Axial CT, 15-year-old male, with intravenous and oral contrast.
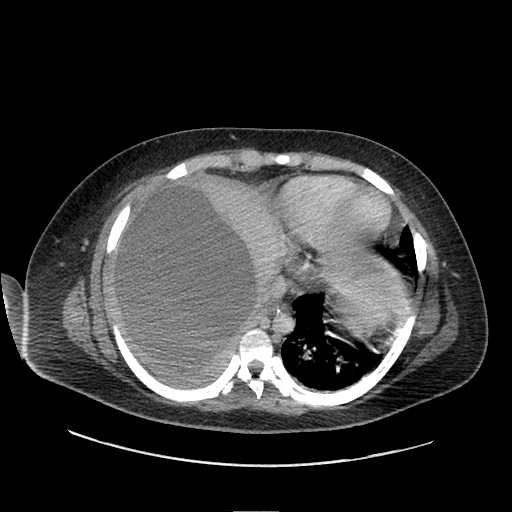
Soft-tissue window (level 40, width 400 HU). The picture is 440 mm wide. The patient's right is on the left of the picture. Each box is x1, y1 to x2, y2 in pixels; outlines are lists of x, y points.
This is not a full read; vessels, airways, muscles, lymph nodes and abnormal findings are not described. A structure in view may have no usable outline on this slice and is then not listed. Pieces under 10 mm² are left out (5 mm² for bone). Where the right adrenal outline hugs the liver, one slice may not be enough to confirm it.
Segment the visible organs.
| Organ or tissue | Where |
|---|---|
| Spinal canal | outline [252, 360, 258, 360, 261, 362, 261, 371, 253, 372, 250, 370, 248, 363] |
| Left lung | outline [306, 294, 322, 296, 321, 320, 324, 325, 323, 333, 328, 338, 349, 348, 361, 344, 370, 352, 380, 355, 376, 365, 348, 385, 336, 389, 310, 387, 291, 374, 284, 365, 282, 345, 296, 326, 292, 303] with a hole [304, 345, 316, 348, 312, 351, 310, 360, 301, 357]; outline [405, 228, 407, 228, 411, 234, 413, 252, 415, 254, 415, 269, 410, 271, 403, 271, 399, 269, 386, 256, 387, 252, 395, 250, 399, 247, 400, 236] |
| Heart | outline [304, 175, 352, 177, 374, 187, 391, 205, 391, 216, 383, 233, 365, 247, 334, 255, 324, 255, 301, 242, 287, 225, 278, 206, 277, 194, 283, 183] |
| Esophagus | outline [276, 300, 281, 300, 288, 303, 290, 307, 289, 310, 284, 313, 276, 315, 270, 313, 269, 305] |
| Liver | outline [181, 179, 221, 182, 259, 197, 278, 220, 288, 249, 288, 255, 222, 371, 208, 383, 188, 388, 176, 388, 162, 382, 139, 362, 122, 335, 113, 298, 114, 259, 124, 229, 156, 191]; outline [361, 255, 380, 257, 397, 275, 406, 298, 406, 312, 400, 323, 394, 319, 371, 335, 355, 338, 343, 327, 331, 308, 324, 291, 324, 276, 333, 263] |
| Bones | outline [126, 207, 129, 207, 128, 218, 119, 235, 115, 247, 108, 251, 107, 244, 112, 226, 120, 212]; outline [411, 316, 414, 320, 410, 334, 387, 371, 361, 395, 333, 405, 299, 402, 290, 395, 284, 395, 270, 379, 261, 380, 263, 389, 258, 398, 249, 384, 252, 380, 261, 380, 264, 364, 255, 358, 247, 366, 250, 377, 243, 380, 236, 371, 229, 379, 231, 387, 226, 393, 220, 390, 217, 395, 200, 400, 171, 399, 148, 387, 134, 373, 122, 355, 114, 332, 115, 326, 133, 357, 156, 381, 178, 390, 193, 390, 213, 383, 225, 371, 232, 356, 240, 354, 244, 336, 252, 330, 259, 330, 269, 340, 271, 356, 280, 359, 285, 371, 297, 385, 310, 392, 324, 394, 346, 390, 374, 371, 392, 347, 397, 337, 396, 330]; outline [181, 164, 185, 166, 186, 173, 176, 178, 168, 177, 168, 174, 174, 168]; x1=276 y1=156 x2=289 y2=163; outline [366, 169, 380, 177, 390, 187, 392, 193, 382, 191, 366, 179, 363, 176, 364, 170]; outline [417, 233, 421, 236, 426, 244, 426, 261, 424, 267, 421, 270, 418, 268, 416, 252, 414, 248, 414, 236] |
| Skin surface | outline [219, 127, 345, 132, 378, 142, 413, 163, 432, 182, 449, 207, 479, 277, 487, 313, 488, 337, 485, 355, 475, 374, 448, 393, 372, 423, 336, 431, 262, 436, 147, 421, 35, 373, 16, 345, 2, 297, 1, 279, 24, 276, 38, 239, 60, 205, 78, 184, 108, 159, 151, 138, 184, 130] |